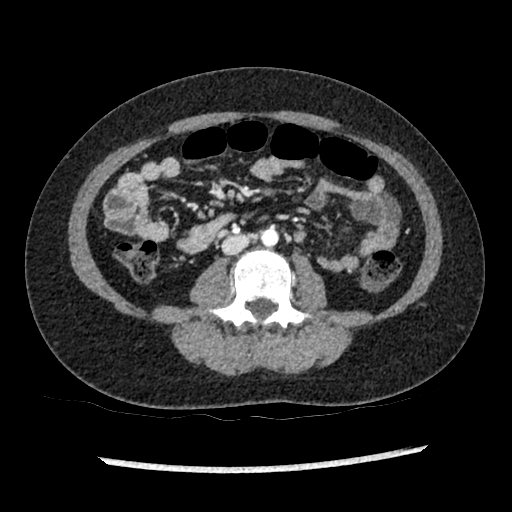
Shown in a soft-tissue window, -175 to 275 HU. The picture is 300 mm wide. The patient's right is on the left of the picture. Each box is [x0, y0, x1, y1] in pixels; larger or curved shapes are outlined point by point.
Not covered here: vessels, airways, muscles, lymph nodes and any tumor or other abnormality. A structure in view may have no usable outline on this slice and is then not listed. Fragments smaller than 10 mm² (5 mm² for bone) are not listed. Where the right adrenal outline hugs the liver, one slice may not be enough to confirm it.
Axial CT, 9-year-old girl, IV contrast given.
On this slice:
Small intestine: outline 165,157 174,158 178,162 178,171 170,177 160,175 155,179 149,179 145,185 148,193 148,219 164,221 167,225 167,236 159,240 135,234 128,235 107,227 102,221 104,218 103,199 105,194 116,185 119,176 124,172 136,173 145,163 150,161 158,163; outline 222,213 234,213 237,215 233,221 226,223 219,230 212,242 204,250 198,253 189,254 180,250 176,246 176,242 183,238 193,226 205,223; outline 248,119 261,120 270,132 280,122 301,124 320,136 339,136 374,152 384,187 394,196 401,210 400,232 394,245 380,246 363,257 359,256 359,265 355,269 348,267 336,272 318,262 318,256 336,260 349,253 355,254 364,234 377,228 369,221 354,218 348,208 352,200 348,195 330,192 318,210 304,202 321,176 350,190 361,191 368,187 363,181 342,177 315,160 307,159 302,168 286,167 281,174 274,174 270,181 265,181 250,169 255,161 269,155 267,144 253,152 228,149 219,156 196,162 186,162 181,158 182,142 193,131 209,125 227,127; [240, 208, 258, 218]; [293, 230, 305, 242]; [336, 225, 353, 239]; 55.4 cm²
Large intestine: outline 144,239 153,239 158,242 159,259 153,266 155,272 154,277 149,282 141,284 136,282 128,269 112,256 112,250 119,242 123,241 138,243; outline 380,248 387,248 395,253 401,262 401,270 395,279 382,290 370,291 363,289 359,285 359,278 363,264 372,252; 9.9 cm²
Bones: outline 256,250 267,250 277,254 286,262 291,275 289,302 295,310 307,315 301,321 297,323 290,321 285,327 276,321 264,323 278,309 278,303 265,296 256,296 244,302 244,307 254,317 255,322 245,320 237,326 231,320 224,320 211,311 224,308 233,302 236,297 234,286 236,264 244,255
Skin surface: outline 246,66 302,70 367,92 404,117 434,147 462,186 475,214 483,245 485,276 481,304 473,327 459,351 421,385 394,397 357,406 274,403 203,410 150,409 113,399 84,383 55,356 40,333 28,300 24,257 34,208 59,162 96,122 142,92 186,76